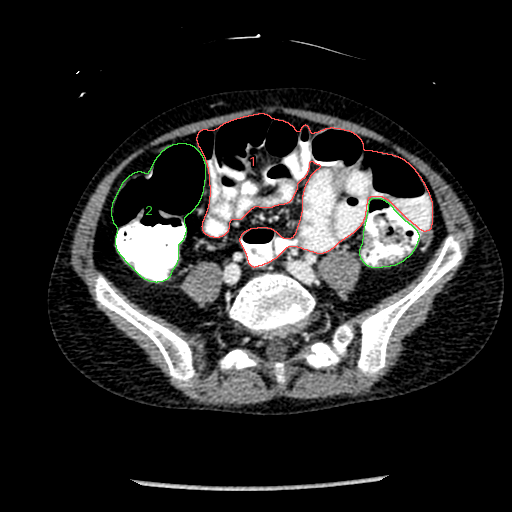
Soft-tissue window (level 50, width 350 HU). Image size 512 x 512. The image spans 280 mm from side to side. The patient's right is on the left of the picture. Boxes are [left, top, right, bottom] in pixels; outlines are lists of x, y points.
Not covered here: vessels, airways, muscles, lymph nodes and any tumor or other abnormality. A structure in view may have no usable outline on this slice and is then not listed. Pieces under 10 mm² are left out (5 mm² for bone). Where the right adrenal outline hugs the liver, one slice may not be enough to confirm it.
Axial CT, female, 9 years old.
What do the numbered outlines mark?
1: small bowel
2: large bowel
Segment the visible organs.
Small bowel: outline 258,113 288,122 297,131 305,124 312,133 330,127 349,130 361,139 365,150 404,159 415,169 429,192 431,228 426,231 419,229 387,199 371,196 361,225 330,250 316,253 289,246 271,261 251,266 239,241 241,234 250,228 267,227 284,238 292,237 302,211 305,184 320,166 312,161 309,163 307,174 297,184 289,202 272,207 255,206 241,219 232,219 224,235 213,237 205,234 201,226 209,203 210,186 197,134 202,129 213,130 230,120; area 63.6 cm²
Large bowel: outline 177,143 190,144 202,155 205,163 203,192 198,204 184,218 186,232 178,245 178,260 170,276 163,281 149,281 141,277 116,249 117,228 111,216 112,202 129,175 137,171 147,173 160,152; outline 371,198 381,198 388,202 419,234 412,253 395,265 371,267 360,258 359,249 363,238 368,203; area 35.0 cm²
Bone: outline 100,277 130,307 168,329 187,344 191,357 191,369 193,371 187,380 181,380 170,373 163,354 147,334 123,316 105,306 97,298 96,285; [222, 349, 255, 368]; outline 267,274 290,278 307,291 314,304 306,318 268,329 255,329 231,316 230,311 240,291 255,278; [307, 343, 338, 367]; [334, 326, 353, 353]; outline 449,237 457,243 461,257 455,265 409,305 398,318 386,344 383,366 376,372 364,373 358,363 362,348 362,323 411,292 427,275
Body surface (skin): outline 283,87 325,90 373,108 411,133 456,178 487,226 501,259 503,299 489,339 465,366 428,387 387,399 287,415 156,407 125,399 96,385 68,361 58,346 50,326 47,302 50,275 60,242 87,184 129,135 174,106 219,92